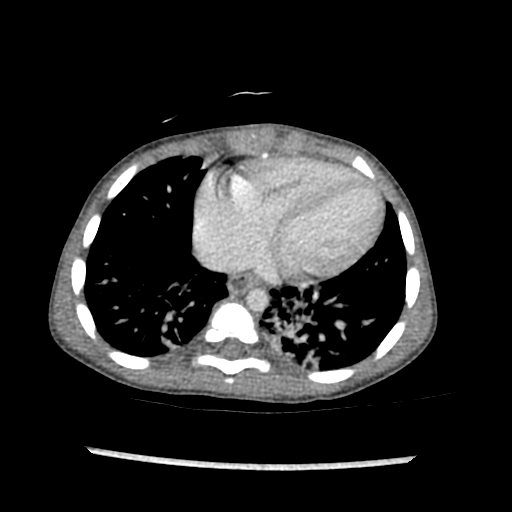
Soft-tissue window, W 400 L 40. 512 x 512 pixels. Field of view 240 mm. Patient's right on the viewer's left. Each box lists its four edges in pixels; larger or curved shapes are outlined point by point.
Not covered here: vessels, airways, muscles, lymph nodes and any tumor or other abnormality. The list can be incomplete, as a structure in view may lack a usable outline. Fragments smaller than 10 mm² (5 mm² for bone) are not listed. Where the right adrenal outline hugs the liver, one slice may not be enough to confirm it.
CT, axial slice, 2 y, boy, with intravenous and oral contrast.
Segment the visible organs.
Right lung: outline (193, 156) (200, 160) (199, 169) (203, 175) (191, 201) (189, 253) (200, 268) (224, 276) (223, 285) (227, 293) (211, 304) (203, 325) (185, 341) (180, 336) (179, 327) (184, 323) (185, 313) (196, 301) (190, 299) (176, 309) (167, 294) (175, 289) (178, 296) (189, 294) (192, 291) (190, 283) (198, 274) (194, 272) (183, 282) (177, 279) (171, 282) (156, 296) (169, 307) (159, 323) (159, 340) (150, 352) (133, 353) (113, 345) (98, 329) (86, 297) (90, 250) (104, 213) (139, 173) (169, 158) (185, 160) with a hole (109, 275) (114, 275) (118, 283) (107, 286) (94, 284) with a hole (119, 317) (129, 319) (123, 329) (111, 323)
Heart: outline (259, 156) (324, 158) (346, 166) (375, 185) (383, 197) (385, 214) (381, 229) (368, 250) (334, 275) (290, 285) (266, 285) (253, 272) (218, 271) (203, 265) (194, 255) (192, 234) (196, 197) (204, 178) (212, 169) (226, 162)
Spinal canal: left=219, top=338, right=244, bottom=357
Esophagus: left=228, top=274, right=254, bottom=296
Left lung: outline (389, 209) (397, 220) (403, 245) (403, 300) (397, 318) (383, 337) (365, 356) (356, 359) (355, 352) (351, 355) (341, 347) (330, 345) (328, 334) (323, 329) (327, 321) (342, 344) (348, 344) (346, 331) (352, 324) (341, 315) (342, 310) (351, 304) (340, 298) (346, 289) (344, 287) (331, 295) (327, 293) (327, 284) (349, 270) (375, 246) (384, 231) with a hole (374, 315) (379, 317) (372, 325) (363, 330) (357, 328) (359, 316)
Bones: left=71, top=260, right=85, bottom=293; left=77, top=305, right=94, bottom=337; left=83, top=216, right=99, bottom=245; left=108, top=166, right=135, bottom=197; left=111, top=352, right=147, bottom=369; outline (207, 355) (229, 361) (253, 358) (266, 362) (269, 365) (269, 367) (266, 371) (262, 371) (256, 367) (245, 367) (235, 373) (225, 373) (213, 365) (202, 364) (198, 361) (198, 359) (201, 356); left=205, top=303, right=257, bottom=343; left=310, top=370, right=351, bottom=383; left=352, top=156, right=372, bottom=177; left=377, top=323, right=404, bottom=357; left=399, top=213, right=414, bottom=252; left=406, top=269, right=419, bottom=306
Skin surface: outline (256, 123) (285, 124) (342, 138) (370, 152) (394, 177) (415, 216) (435, 294) (436, 324) (424, 349) (395, 373) (353, 394) (327, 401) (285, 405) (143, 391) (116, 382) (68, 354) (50, 330) (50, 295) (66, 240) (87, 198) (102, 177) (127, 155) (155, 140) (208, 128)